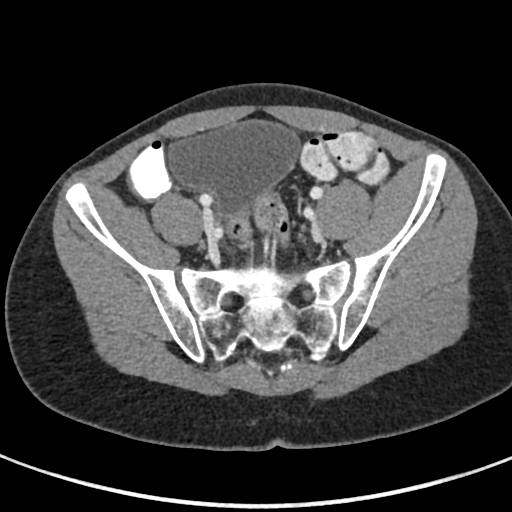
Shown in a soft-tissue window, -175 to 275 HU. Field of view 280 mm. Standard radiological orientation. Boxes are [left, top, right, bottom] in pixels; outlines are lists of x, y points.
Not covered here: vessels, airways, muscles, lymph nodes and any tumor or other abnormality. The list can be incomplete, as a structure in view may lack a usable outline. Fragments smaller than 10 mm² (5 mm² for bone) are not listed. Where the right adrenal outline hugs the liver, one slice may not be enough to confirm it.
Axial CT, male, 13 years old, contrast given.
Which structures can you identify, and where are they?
The large intestine is at [126, 139, 173, 205]; outline 273,188 279,193 287,210 291,234 290,245 286,248 276,246 265,233 256,227 252,230 252,245 250,247 240,247 230,243 224,232 224,217 246,208; outline 346,130 365,132 381,145 390,167 389,174 383,181 375,185 364,185 345,171 338,172 332,180 326,181 312,176 301,167 299,160 306,139 319,134; 25.6 cm². The urinary bladder is at outline 249,119 275,122 293,131 300,139 299,154 293,167 278,182 247,205 225,214 217,208 210,191 185,186 173,176 167,162 167,147 179,140; 24.9 cm². The bones are at outline 77,183 84,185 112,237 136,261 152,269 173,272 176,289 198,329 200,315 182,282 185,268 235,272 266,268 279,274 299,274 346,262 349,278 343,293 332,305 336,329 331,345 322,357 314,359 309,345 292,335 289,334 279,348 271,350 257,346 245,335 225,359 217,359 200,337 203,359 193,359 174,339 142,275 99,240 66,199 67,191 with a hole 303,281 308,281 317,293 316,300 305,309 294,306 285,297 295,284 with a hole 229,290 238,291 250,299 241,309 225,312 219,307 219,300 with a hole 318,312 324,316 327,338 323,345 316,336 307,336 297,329 299,318 306,319 with a hole 225,315 240,320 244,327 230,342 225,341 218,346 211,328 204,324 208,317; outline 430,154 437,154 446,162 433,205 421,225 389,265 365,323 353,341 345,349 341,349 338,342 342,308 354,288 355,259 384,247 404,226 417,200 426,160. The skin surface is at outline 246,82 297,84 346,98 452,144 479,169 499,197 510,206 511,213 510,391 456,417 410,433 342,447 276,448 270,451 204,451 145,443 63,417 32,394 14,364 1,323 0,302 16,249 43,198 67,168 131,126 195,94.